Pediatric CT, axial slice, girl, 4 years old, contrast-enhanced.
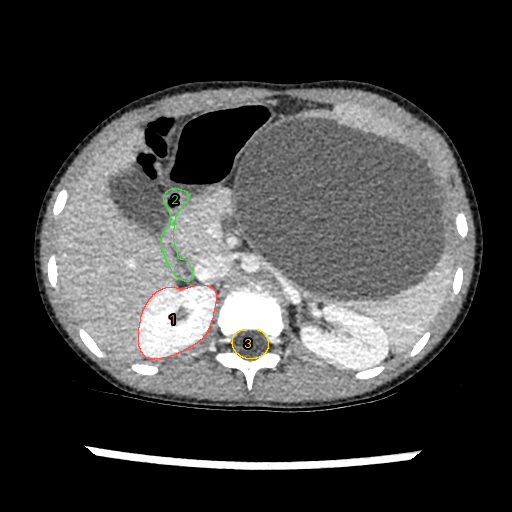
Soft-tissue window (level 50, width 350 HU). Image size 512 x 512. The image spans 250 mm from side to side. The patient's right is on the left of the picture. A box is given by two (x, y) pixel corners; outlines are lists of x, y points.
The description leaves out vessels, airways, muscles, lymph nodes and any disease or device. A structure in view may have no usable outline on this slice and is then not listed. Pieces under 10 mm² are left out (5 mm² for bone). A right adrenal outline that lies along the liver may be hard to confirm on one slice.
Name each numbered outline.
1: right kidney
2: duodenum
3: spinal canal
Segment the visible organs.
- Spinal canal: (231, 329)-(268, 358)
- Liver: outline (138, 125) (141, 126) (139, 147) (131, 161) (112, 165) (104, 171) (105, 191) (121, 216) (156, 240) (165, 266) (177, 283) (161, 285) (146, 297) (135, 328) (141, 360) (124, 362) (96, 343) (75, 317) (60, 280) (57, 242) (62, 215) (75, 187) (116, 141); about 33.4 cm² on this slice
- Gallbladder: outline (129, 164) (133, 164) (138, 168) (167, 211) (168, 220) (166, 225) (155, 233) (144, 231) (132, 222) (118, 209) (110, 196) (106, 173) (113, 167); about 6.5 cm² on this slice
- Spleen: outline (343, 100) (371, 106) (412, 130) (434, 156) (449, 191) (455, 233) (455, 259) (449, 289) (441, 308) (422, 335) (396, 355) (392, 354) (388, 331) (378, 319) (346, 305) (322, 303) (297, 290) (253, 252) (234, 218) (234, 180) (253, 139) (282, 117) (311, 108) (331, 110); about 92.3 cm² on this slice
- Stomach: outline (247, 101) (267, 102) (275, 114) (247, 143) (226, 181) (211, 187) (192, 189) (165, 180) (166, 163) (180, 127) (187, 118) (211, 108); about 14.6 cm² on this slice
- Pancreas: (175, 189)-(230, 256); about 5.9 cm² on this slice
- Duodenum: outline (171, 188) (184, 190) (188, 194) (187, 201) (175, 217) (173, 240) (178, 257) (181, 259) (187, 259) (191, 267) (192, 276) (189, 281) (179, 279) (174, 275) (168, 266) (162, 252) (160, 241) (161, 234) (170, 223) (170, 214) (163, 200) (163, 195); about 3.5 cm² on this slice
- Large intestine: outline (161, 115) (175, 116) (178, 119) (178, 127) (163, 164) (162, 186) (158, 189) (149, 182) (140, 168) (134, 163) (134, 159) (140, 149) (143, 131) (147, 121); about 4.7 cm² on this slice
- Right kidney: outline (194, 285) (207, 285) (216, 292) (213, 318) (206, 334) (197, 343) (174, 355) (154, 359) (145, 357) (138, 346) (138, 327) (148, 299) (165, 287) (186, 288); about 10.8 cm² on this slice
- Left kidney: outline (327, 305) (341, 306) (377, 321) (385, 330) (389, 340) (387, 356) (372, 367) (354, 371) (333, 365) (307, 348) (299, 336) (302, 327) (316, 325) (327, 332) (333, 330) (322, 312); about 9.6 cm² on this slice
- Skeleton: (47, 256)-(58, 286); (53, 190)-(67, 214); (79, 329)-(102, 357); (132, 364)-(157, 375); outline (228, 352) (234, 353) (242, 359) (249, 362) (256, 360) (266, 353) (276, 354) (279, 357) (279, 359) (272, 368) (259, 368) (254, 374) (251, 388) (248, 388) (246, 377) (241, 370) (236, 367) (227, 367) (217, 359) (216, 357) (219, 354) (224, 354); (218, 288)-(283, 340); (356, 366)-(383, 379); (410, 332)-(429, 355); (453, 268)-(462, 293); (456, 214)-(467, 236)
- Outer skin contour: outline (221, 80) (273, 83) (354, 80) (375, 84) (403, 96) (422, 109) (453, 143) (471, 182) (479, 210) (482, 233) (479, 276) (473, 299) (457, 331) (426, 366) (402, 384) (360, 403) (332, 409) (201, 409) (156, 403) (132, 396) (103, 379) (68, 345) (51, 321) (36, 280) (34, 239) (42, 201) (60, 166) (87, 134) (130, 102) (178, 84)